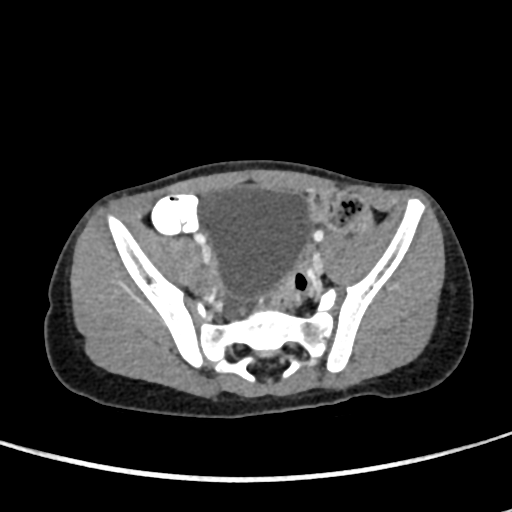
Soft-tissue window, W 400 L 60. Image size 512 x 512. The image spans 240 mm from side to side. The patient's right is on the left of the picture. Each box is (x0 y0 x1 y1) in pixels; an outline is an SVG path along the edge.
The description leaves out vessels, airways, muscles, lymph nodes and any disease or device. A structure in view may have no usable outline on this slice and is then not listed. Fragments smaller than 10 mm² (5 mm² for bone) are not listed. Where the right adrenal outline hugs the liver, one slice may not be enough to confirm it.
Axial CT image, 3-year-old female, with contrast.
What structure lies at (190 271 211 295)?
Gonad (ovary).
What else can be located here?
- Small intestine: (151 194 198 236)
- Urinary bladder: outline M240 185L280 187L301 193L309 210L311 225L299 257L276 286L241 313L229 316L225 312L224 287L214 250L199 224L198 204L213 192Z
- Rectum: (268 293 292 310)
- Large intestine: outline M308 247L310 249V263L309 267L305 270V272L308 278L309 286L306 292L302 296H300L297 293H295L292 296L280 291H275L280 282L289 274Z; (308 189 373 236)
- Skeleton: outline M110 216L123 224L153 266L182 292L183 304L192 320L202 358V363L198 367L182 356L162 317L128 272L109 227Z; outline M331 289L335 292V298L333 305L326 311L332 318V327L329 335L323 339L325 347L318 356L313 357L300 343L289 340L273 350L254 349L243 342L226 345L223 357L230 364L251 358L245 366L246 371L254 378L250 381L234 372L218 371L215 367L218 362L212 361L203 352L200 336L201 327L205 323L224 326L246 320L261 311H277L308 319L317 313L321 297Z; (283 361 299 377); outline M410 199L419 200L424 209L408 248L365 309L346 364L339 371L332 372L327 368L328 357L336 335L339 313L347 295V288L361 281L382 257L402 222Z
- Outer skin contour: outline M245 159L298 162L365 180L406 184L419 188L435 200L461 246L473 294L469 340L459 363L445 380L431 389L404 397H362L324 407L236 421H193L114 411L75 393L60 381L50 365L44 341L49 284L58 256L85 212L104 196L124 188L195 166Z